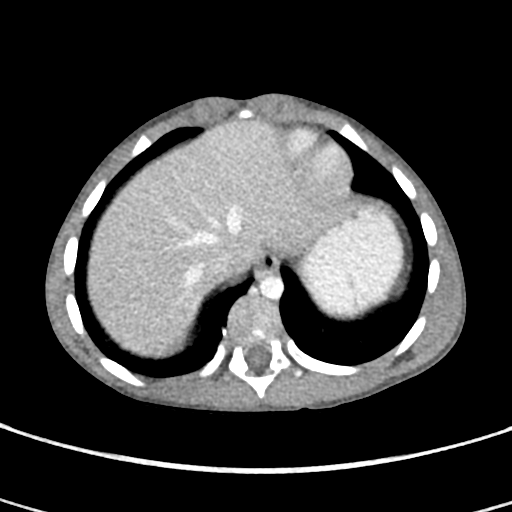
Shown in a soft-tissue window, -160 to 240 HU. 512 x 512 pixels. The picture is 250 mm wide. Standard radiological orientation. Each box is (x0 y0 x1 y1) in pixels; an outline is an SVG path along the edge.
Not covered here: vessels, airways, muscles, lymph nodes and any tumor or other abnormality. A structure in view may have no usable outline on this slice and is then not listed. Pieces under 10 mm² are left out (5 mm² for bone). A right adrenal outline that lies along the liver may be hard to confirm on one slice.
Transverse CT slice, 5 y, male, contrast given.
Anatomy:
The spinal canal is at (245 343 270 370). Right lung at outline M90 221L91 228L87 235L81 263L83 300L101 339L108 349L117 352L121 358L126 356L133 362L141 364L146 362L164 363L177 358L196 344L203 332L210 307L217 298L228 290L237 289L247 283L245 290L229 306L225 320L219 326L221 334L210 359L184 373L157 376L145 371H138L113 359L97 345L85 325L77 296L79 248L84 229Z; outline M180 128L195 129L197 130V132L170 145L148 159L131 172L111 191L108 197L97 210L109 184L135 158L143 152H145L163 136Z. Left lung at outline M334 133L363 151L391 175L419 220L427 250L425 292L407 332L376 357L350 364L313 357L303 351L286 330L280 313V301L286 288L283 270L288 269L292 273L308 307L319 318L324 322L351 326L382 317L404 299L410 290L416 251L410 230L398 209L382 197L355 187L352 159L333 137Z. Heart at outline M294 125L315 128L327 135L341 148L351 166V180L347 195H333L320 189L291 160L284 147L281 132L284 128Z. Esophagus: (258 249 279 272). The liver is at outline M247 119L272 122L292 164L319 190L330 196L363 197V200L355 209L322 230L296 256L264 248L242 276L221 286L209 297L191 336L177 353L149 359L118 346L94 315L86 288L88 250L100 217L120 188L152 159L210 128Z. Stomach: outline M368 200L383 204L391 214L402 244L401 270L385 296L373 307L355 317L332 316L316 304L298 273L296 262L317 236Z. Skeleton: (63 237 77 274); (66 294 82 333); (82 181 104 215); outline M102 358L111 360L120 365L142 384L135 385L114 375L103 366L100 361Z; (133 136 150 155); (201 345 224 375); outline M273 339L279 341L281 351L288 360L289 364L286 367L282 368L273 377V379L265 388L263 396L260 397L250 384L235 374L229 368V364L232 359L234 350L237 347H240L242 350L244 361L247 365V369L244 372L246 376L262 377L273 374L274 371L270 367V362L272 359L270 341Z; (240 110 251 117); (253 329 264 337); outline M290 340L300 351L311 358L329 364L351 367L356 370L353 373L342 375L326 374L311 370L300 364L289 352L287 344Z; (340 124 366 149); (393 167 415 198); outline M421 317L425 320L423 329L415 340L406 349L397 354L396 352L401 343L414 324Z; (421 213 437 245); (428 260 439 292). Outer skin contour at outline M263 94H289L346 114L378 136L419 177L447 223L461 263L465 284V315L461 330L451 348L424 371L362 399L323 411L306 408L294 411L199 409L135 399L120 393L89 373L62 346L54 332L46 306V270L56 237L92 173L137 128L198 98L225 96L243 99Z.